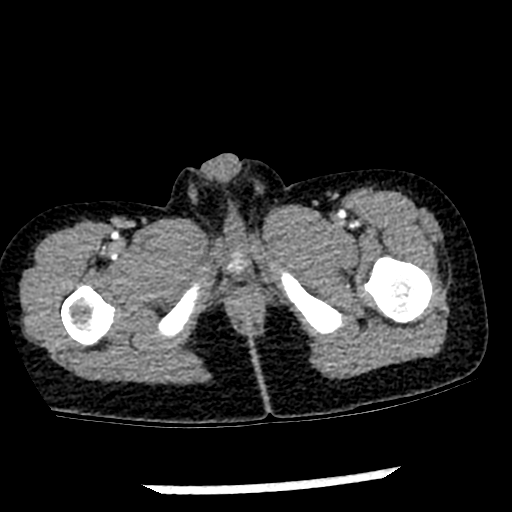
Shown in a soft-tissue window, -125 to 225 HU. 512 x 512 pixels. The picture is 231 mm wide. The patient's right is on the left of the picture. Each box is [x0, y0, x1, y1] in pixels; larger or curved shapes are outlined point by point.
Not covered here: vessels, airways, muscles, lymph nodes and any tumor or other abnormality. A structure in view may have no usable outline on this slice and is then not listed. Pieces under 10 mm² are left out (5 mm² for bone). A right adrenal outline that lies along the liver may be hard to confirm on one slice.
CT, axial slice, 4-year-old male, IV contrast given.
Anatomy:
| Structure | Location |
|---|---|
| Upper right femur | [61, 286, 113, 345] |
| Upper left femur | outline 382,258 415,266 429,280 431,287 429,300 425,307 409,321 398,321 387,316 365,288 372,276 375,263 |
| Remaining bones | outline 194,286 197,287 197,294 193,301 192,310 181,329 173,335 166,335 162,333 159,328 160,322 175,307 187,291; outline 284,273 289,274 295,279 311,296 324,302 339,313 341,318 340,325 333,331 326,333 318,331 311,325 289,298 282,282 282,275 |
| Body surface (skin) | outline 221,155 261,162 291,180 353,170 387,169 415,174 435,185 461,215 479,264 487,312 487,342 476,367 453,383 418,395 323,417 265,420 245,425 119,421 75,415 50,404 24,362 1,302 1,248 31,219 57,206 91,201 158,202 186,170 |